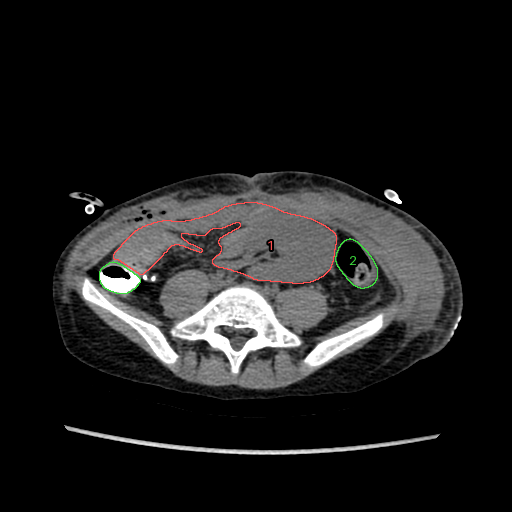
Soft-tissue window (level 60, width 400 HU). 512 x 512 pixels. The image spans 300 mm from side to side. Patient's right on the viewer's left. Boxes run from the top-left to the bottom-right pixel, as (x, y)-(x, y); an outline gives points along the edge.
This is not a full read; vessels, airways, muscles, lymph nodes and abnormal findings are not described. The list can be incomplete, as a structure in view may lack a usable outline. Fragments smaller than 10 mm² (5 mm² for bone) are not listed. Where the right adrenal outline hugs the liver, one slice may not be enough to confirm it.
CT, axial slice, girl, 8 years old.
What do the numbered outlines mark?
1: small intestine
2: large intestine
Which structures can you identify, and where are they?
Small intestine: outline (244, 202) (262, 203) (311, 218) (332, 230) (336, 244) (330, 269) (313, 281) (292, 283) (257, 280) (214, 265) (212, 259) (221, 250) (219, 238) (237, 228) (238, 222) (213, 228) (205, 235) (182, 233) (185, 240) (202, 251) (172, 245) (143, 274) (113, 258) (121, 244) (142, 226) (162, 220) (190, 220) (224, 206)
Large intestine: outline (113, 261) (123, 265) (140, 278) (140, 282) (134, 289) (127, 293) (116, 293) (102, 286) (99, 280) (99, 271) (103, 266); outline (349, 238) (357, 241) (368, 252) (377, 267) (377, 278) (375, 282) (368, 287) (360, 288) (353, 285) (336, 264) (335, 256) (338, 247) (344, 240)
Skeleton: outline (85, 280) (87, 280) (112, 305) (118, 309) (134, 318) (155, 326) (176, 354) (177, 357) (175, 360) (172, 363) (167, 363) (162, 360) (134, 327) (108, 309) (86, 299) (82, 293); outline (231, 288) (248, 288) (260, 295) (271, 308) (277, 321) (295, 335) (299, 343) (251, 349) (235, 373) (223, 350) (213, 347) (203, 338) (188, 339) (172, 333) (177, 324) with a hole (219, 324) (252, 327) (258, 334) (248, 340) (239, 351) (234, 351) (226, 338) (214, 332) (214, 327); outline (379, 315) (381, 315) (382, 317) (382, 324) (372, 334) (355, 341) (318, 365) (310, 365) (305, 361) (308, 355) (322, 342) (357, 328)
Outer skin contour: outline (282, 170) (321, 174) (350, 184) (412, 216) (445, 247) (459, 274) (463, 306) (451, 338) (436, 353) (351, 393) (298, 394) (274, 399) (215, 399) (110, 375) (83, 363) (68, 350) (60, 334) (52, 298) (54, 270) (70, 241) (108, 207) (195, 176) (229, 172) (252, 177) (262, 172)